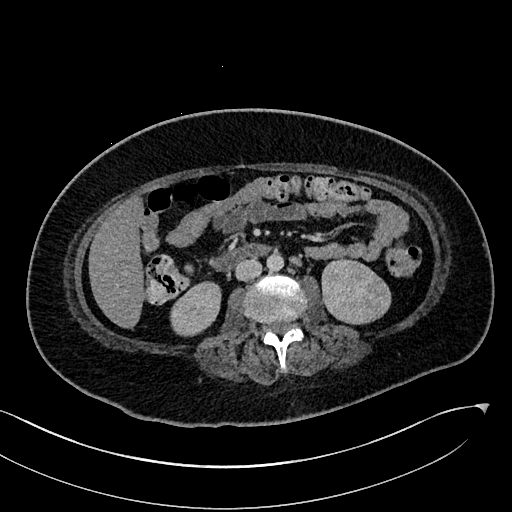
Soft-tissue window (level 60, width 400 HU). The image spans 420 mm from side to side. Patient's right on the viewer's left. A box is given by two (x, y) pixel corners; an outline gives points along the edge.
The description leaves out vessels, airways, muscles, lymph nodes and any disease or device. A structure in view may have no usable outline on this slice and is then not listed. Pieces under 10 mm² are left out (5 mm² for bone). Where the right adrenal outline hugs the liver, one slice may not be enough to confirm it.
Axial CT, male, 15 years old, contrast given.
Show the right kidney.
Outline (205, 281) (212, 281) (220, 288) (221, 302) (217, 315) (215, 319) (200, 332) (194, 335) (179, 335) (174, 331) (170, 323) (172, 308) (175, 302) (188, 290).
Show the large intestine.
Outline (159, 253) (169, 255) (179, 270) (181, 270) (187, 262) (191, 263) (195, 269) (188, 286) (178, 295) (163, 303) (151, 304) (145, 299) (144, 268) (146, 264); outline (282, 173) (330, 176) (365, 185) (371, 189) (372, 195) (367, 200) (354, 200) (345, 205) (334, 205) (295, 194) (286, 201) (255, 198) (210, 217) (201, 234) (186, 247) (180, 248) (165, 241) (166, 233) (174, 229) (188, 212) (203, 204) (229, 198) (255, 178); outline (402, 240) (406, 240) (411, 244) (417, 246) (422, 252) (422, 258) (415, 272) (411, 276) (406, 278) (397, 278) (391, 275) (388, 270) (385, 252) (389, 247).
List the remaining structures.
- Liver: outline (134, 194) (141, 196) (139, 255) (143, 274) (143, 302) (136, 324) (129, 329) (112, 322) (96, 303) (90, 285) (89, 252) (95, 234) (106, 216)
- Duodenum: outline (252, 243) (265, 244) (270, 246) (271, 249) (267, 253) (258, 258) (247, 257) (241, 260) (233, 269) (229, 271) (219, 271) (214, 269) (210, 265) (209, 260) (211, 258)
- Small intestine: outline (207, 174) (218, 174) (228, 179) (231, 183) (229, 196) (216, 201) (207, 201) (199, 196) (181, 202) (175, 201) (159, 218) (158, 248) (151, 253) (146, 252) (141, 243) (140, 216) (149, 192) (156, 187) (190, 182); outline (256, 199) (277, 203) (322, 202) (337, 207) (383, 199) (405, 209) (410, 224) (407, 233) (400, 240) (384, 247) (379, 257) (372, 262) (345, 257) (315, 260) (302, 250) (304, 246) (318, 246) (332, 241) (343, 245) (358, 241) (368, 243) (377, 216) (364, 209) (345, 217) (336, 213) (330, 219) (317, 217) (272, 220) (257, 224) (247, 221) (228, 234) (213, 229) (213, 217)
- Left kidney: outline (338, 259) (350, 259) (363, 264) (388, 286) (391, 300) (388, 309) (381, 317) (367, 323) (348, 323) (338, 319) (328, 310) (321, 288) (322, 271) (329, 262)
- Bones: outline (268, 276) (284, 276) (290, 278) (297, 284) (297, 288) (291, 295) (283, 295) (281, 293) (275, 293) (269, 290) (264, 291) (257, 285) (261, 280); outline (293, 329) (300, 330) (302, 337) (300, 339) (290, 342) (287, 345) (285, 351) (285, 365) (282, 366) (280, 364) (276, 349) (272, 345) (265, 343) (264, 337) (266, 333) (271, 332) (279, 340) (281, 340) (287, 332)
- Skin surface: outline (232, 108) (291, 110) (358, 124) (418, 150) (455, 180) (479, 219) (493, 269) (491, 320) (482, 342) (468, 358) (329, 413) (288, 423) (251, 427) (181, 427) (139, 419) (83, 393) (48, 365) (34, 342) (28, 323) (26, 283) (36, 237) (58, 195) (90, 161) (124, 138) (171, 118)